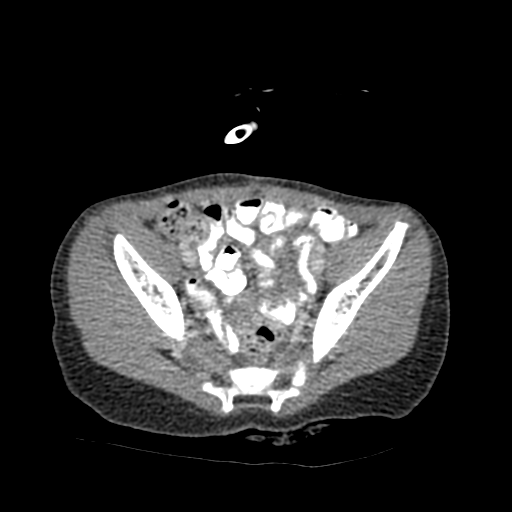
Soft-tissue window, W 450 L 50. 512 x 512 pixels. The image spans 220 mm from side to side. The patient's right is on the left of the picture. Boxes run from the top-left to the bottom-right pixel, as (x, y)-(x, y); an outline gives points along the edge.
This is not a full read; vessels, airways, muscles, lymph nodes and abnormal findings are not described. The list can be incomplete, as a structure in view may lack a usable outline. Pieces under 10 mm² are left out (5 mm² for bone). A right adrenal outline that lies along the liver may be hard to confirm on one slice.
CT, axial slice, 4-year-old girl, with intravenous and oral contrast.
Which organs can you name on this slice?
Large bowel, small bowel and rectum.
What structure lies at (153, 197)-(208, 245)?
Large bowel.
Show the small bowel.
Outline (250, 196) (264, 196) (293, 206) (329, 206) (353, 218) (359, 229) (347, 241) (313, 246) (308, 265) (320, 299) (306, 328) (295, 329) (251, 307) (237, 306) (229, 312) (228, 323) (240, 349) (236, 354) (228, 355) (194, 305) (184, 278) (189, 272) (202, 269) (199, 248) (210, 233) (210, 224) (199, 206) (214, 198).
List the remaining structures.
- Rectum: (231, 310)-(291, 360)
- Bone: outline (118, 234) (121, 234) (142, 259) (173, 289) (183, 315) (184, 339) (177, 340) (164, 335) (164, 332) (149, 316) (130, 289) (114, 256) (114, 239); outline (248, 367) (266, 368) (277, 370) (278, 372) (270, 384) (264, 388) (261, 393) (240, 392) (235, 394) (231, 400) (233, 407) (229, 411) (226, 412) (222, 409) (223, 404) (218, 396) (205, 391) (202, 388) (205, 383) (209, 382) (215, 388) (222, 388) (227, 390) (234, 385) (234, 382) (229, 373) (230, 371); outline (300, 362) (304, 367) (305, 379) (303, 384) (296, 387) (299, 393) (297, 395) (285, 398) (281, 403) (279, 409) (277, 411) (273, 411) (271, 409) (273, 400) (267, 393) (267, 391) (283, 391) (294, 387) (295, 386) (292, 383) (292, 381); outline (397, 221) (407, 224) (407, 227) (391, 267) (362, 302) (345, 333) (315, 362) (312, 338) (322, 306) (335, 287) (356, 274) (371, 259)
- Body surface (skin): outline (216, 173) (291, 179) (357, 196) (394, 201) (414, 209) (430, 224) (439, 238) (447, 263) (449, 333) (439, 372) (427, 394) (413, 409) (396, 417) (338, 421) (299, 440) (279, 444) (248, 435) (180, 437) (141, 431) (104, 418) (73, 394) (60, 371) (52, 335) (51, 274) (66, 233) (85, 210) (100, 201)